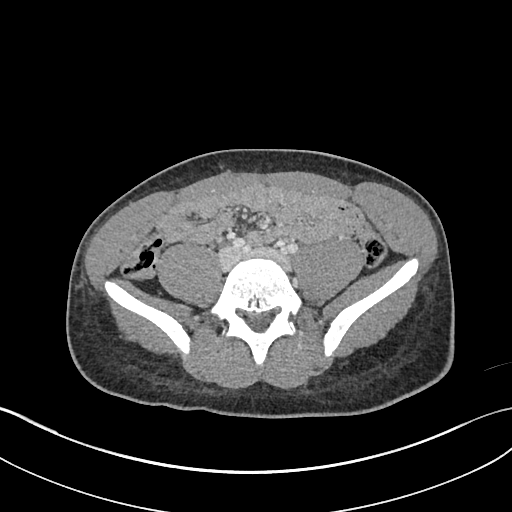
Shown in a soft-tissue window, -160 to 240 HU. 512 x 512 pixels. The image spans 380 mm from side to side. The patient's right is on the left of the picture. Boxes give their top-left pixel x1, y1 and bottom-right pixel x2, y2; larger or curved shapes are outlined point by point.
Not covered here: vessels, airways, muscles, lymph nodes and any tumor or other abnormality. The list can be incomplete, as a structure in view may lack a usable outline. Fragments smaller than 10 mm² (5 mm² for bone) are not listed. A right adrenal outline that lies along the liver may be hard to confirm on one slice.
CT, axial slice, 15-year-old male, contrast given.
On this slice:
- Small intestine: outline [254, 183, 347, 200, 363, 212, 374, 233, 360, 238, 338, 236, 309, 244, 285, 236, 252, 246, 246, 240, 246, 234, 269, 228, 273, 220, 267, 212, 253, 212, 242, 204, 229, 210, 235, 217, 234, 223, 210, 243, 182, 241, 168, 244, 155, 228, 159, 219, 179, 202, 238, 190]
- Large intestine: x1=119 y1=232 x2=164 y2=280; x1=361 y1=235 x2=388 y2=269
- Bones: outline [106, 282, 114, 283, 137, 300, 173, 318, 182, 327, 189, 338, 189, 350, 187, 353, 178, 347, 172, 339, 152, 321, 122, 306, 113, 299, 105, 288]; outline [256, 258, 268, 259, 277, 264, 300, 300, 296, 312, 290, 311, 287, 317, 294, 331, 275, 338, 268, 346, 264, 360, 259, 364, 254, 359, 248, 343, 238, 336, 227, 335, 229, 322, 212, 311, 234, 267, 240, 262] with a hole [276, 306, 282, 310, 262, 333, 252, 331, 235, 314, 237, 307, 259, 312]; outline [413, 259, 418, 263, 415, 273, 404, 284, 359, 315, 346, 330, 331, 354, 326, 355, 324, 338, 331, 323, 338, 314, 380, 288, 407, 262]
- Skin surface: outline [242, 148, 311, 150, 355, 160, 397, 178, 428, 202, 445, 234, 453, 288, 453, 358, 447, 372, 438, 381, 400, 401, 366, 413, 247, 417, 131, 401, 99, 389, 82, 375, 68, 346, 66, 306, 74, 258, 89, 226, 118, 198, 158, 172, 209, 152]